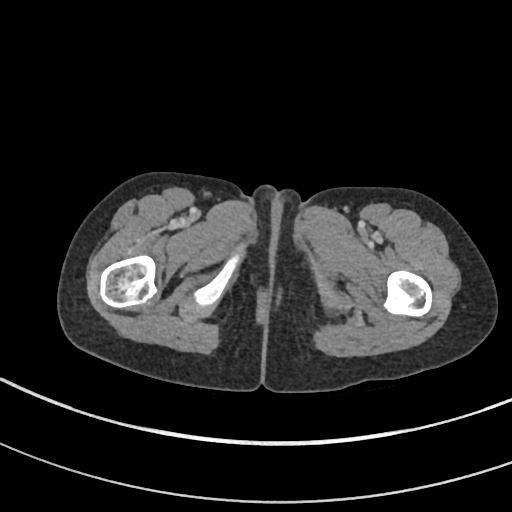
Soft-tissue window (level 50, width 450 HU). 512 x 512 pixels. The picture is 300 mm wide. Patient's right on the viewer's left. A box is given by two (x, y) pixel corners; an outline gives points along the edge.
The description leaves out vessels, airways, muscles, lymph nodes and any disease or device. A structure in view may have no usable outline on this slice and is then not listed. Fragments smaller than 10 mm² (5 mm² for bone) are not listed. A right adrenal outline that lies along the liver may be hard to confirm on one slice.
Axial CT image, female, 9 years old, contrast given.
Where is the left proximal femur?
At (384, 270)-(431, 316).
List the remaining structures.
Right proximal femur: (100, 255)-(156, 307)
Other bones: outline (236, 256) (237, 260) (235, 265) (219, 296) (211, 303) (204, 305) (200, 304) (196, 300) (195, 293) (199, 289) (207, 285) (223, 269) (224, 266) (232, 258)
Skin surface: outline (150, 172) (197, 174) (225, 180) (247, 190) (272, 186) (303, 195) (345, 186) (385, 186) (419, 192) (446, 209) (482, 255) (497, 295) (495, 322) (479, 345) (446, 367) (323, 393) (214, 391) (159, 381) (107, 363) (76, 347) (62, 329) (57, 310) (62, 264) (74, 234) (87, 215) (120, 184)